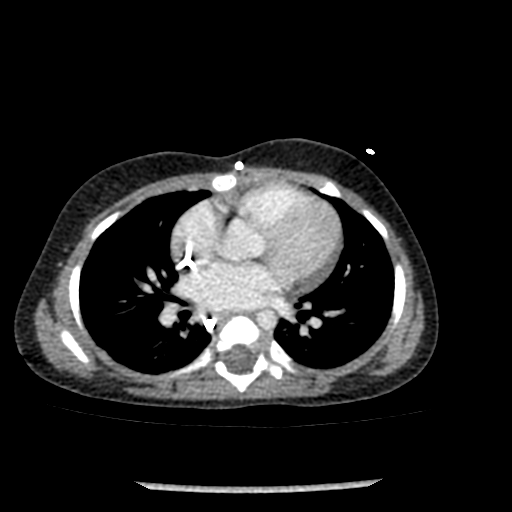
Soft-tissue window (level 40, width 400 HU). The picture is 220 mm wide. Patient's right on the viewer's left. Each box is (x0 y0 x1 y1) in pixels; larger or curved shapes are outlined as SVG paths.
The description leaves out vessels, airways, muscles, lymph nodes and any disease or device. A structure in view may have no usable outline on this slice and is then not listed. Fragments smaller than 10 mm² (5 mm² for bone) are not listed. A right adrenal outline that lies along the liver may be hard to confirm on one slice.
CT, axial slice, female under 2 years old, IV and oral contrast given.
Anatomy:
The vertebral canal is at (225 343 256 373). Right lung at outline M201 190L207 195L185 209L169 232V258L176 278L169 279L162 269L160 273L165 281L162 282L148 263L145 266L147 281L133 280L140 290L136 298H161L162 305L156 319L168 333H175L185 340L196 327L203 330L209 340L182 365L157 372L140 371L114 358L98 344L86 326L80 306V277L84 264L99 237L137 206L164 194Z. Left lung: outline M335 199L361 215L381 237L393 270V297L386 324L370 346L340 365L313 367L294 359L276 340L274 332L281 322L286 321L297 326L301 336H307L310 329L319 328L324 319L332 315L330 311H316L307 296L329 277L344 246L342 222L332 202Z. The heart is at outline M277 183L301 187L323 199L335 211L341 227V242L331 269L300 295L257 311L207 309L193 303L179 285L171 254L172 233L180 217L208 198Z. Esophagus: (202 312 222 333). Bone: (61 331 87 362); (69 266 79 323); outline M116 213L117 216L115 219L94 238H92V234L96 227L105 219Z; outline M207 350L209 351L210 358L204 365L192 368L188 371H182L198 362Z; (212 175 235 190); outline M260 355L263 356L268 365L265 369H262L242 391H240L235 385L219 374L216 370V363L221 362L225 366L226 370L231 374H251L254 371V366Z; (217 316 258 350); (269 365 281 378); (270 341 290 369); (320 182 339 195); outline M365 210L382 224L385 228L386 236H384L367 218L364 214Z; (394 266 405 322). The body surface (skin) is at outline M284 138L322 142L359 159L384 184L413 230L431 274L438 310L433 351L413 378L383 395L338 405L180 409L122 404L79 395L50 383L28 365L15 336L17 306L58 215L82 184L109 166L145 154L177 151L220 155Z.